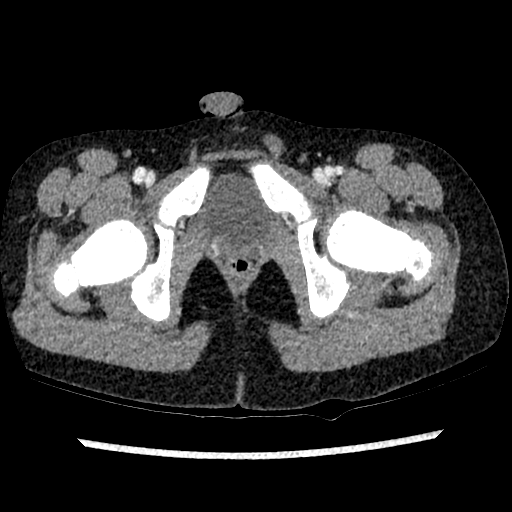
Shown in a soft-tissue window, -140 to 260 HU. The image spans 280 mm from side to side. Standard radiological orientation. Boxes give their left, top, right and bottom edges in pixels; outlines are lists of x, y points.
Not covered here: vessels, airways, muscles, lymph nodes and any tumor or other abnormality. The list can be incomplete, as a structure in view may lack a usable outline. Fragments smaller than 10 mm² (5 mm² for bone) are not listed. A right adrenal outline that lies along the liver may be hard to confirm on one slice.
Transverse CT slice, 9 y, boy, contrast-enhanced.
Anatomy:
| Label | Position |
|---|---|
| Right proximal femur | outline (116, 219) (130, 222) (143, 236) (146, 252) (140, 268) (122, 279) (92, 286) (79, 285) (69, 295) (60, 295) (53, 283) (58, 265) (67, 263) (96, 230) |
| Urinary bladder | outline (228, 174) (240, 174) (250, 178) (257, 186) (271, 215) (273, 230) (270, 236) (256, 247) (247, 249) (223, 247) (210, 241) (202, 230) (202, 209) (208, 187) (215, 178) |
| Rectum | outline (237, 256) (248, 258) (253, 263) (253, 275) (251, 279) (243, 286) (234, 285) (229, 280) (226, 273) (227, 261) (230, 258) |
| Gonad (testis) | outline (266, 133) (272, 133) (281, 138) (283, 143) (283, 150) (281, 153) (275, 153) (265, 145) (262, 136) |
| Left proximal femur | outline (349, 212) (369, 216) (424, 243) (431, 254) (431, 264) (425, 276) (416, 280) (410, 272) (403, 269) (359, 269) (334, 259) (328, 250) (328, 232) (335, 220) |
| Other bones | outline (155, 224) (173, 231) (173, 249) (169, 278) (170, 311) (166, 318) (159, 321) (153, 320) (143, 314) (131, 298) (131, 283) (134, 278) (143, 272) (149, 264) (155, 263) (159, 255) (160, 239) (155, 230); outline (198, 168) (205, 168) (208, 172) (208, 181) (205, 193) (198, 210) (189, 215) (181, 215) (175, 221) (173, 226) (162, 223) (158, 216) (161, 202) (166, 195); outline (258, 164) (267, 164) (303, 196) (311, 213) (308, 218) (316, 219) (312, 234) (315, 252) (321, 258) (325, 256) (334, 267) (345, 274) (348, 290) (337, 309) (326, 316) (315, 315) (309, 306) (305, 268) (297, 238) (299, 224) (290, 212) (276, 212) (267, 205) (252, 171) |
| Skin surface | outline (218, 92) (233, 94) (250, 108) (307, 124) (383, 130) (414, 136) (451, 155) (475, 183) (489, 207) (510, 266) (510, 298) (493, 342) (454, 367) (386, 395) (364, 401) (328, 401) (290, 411) (183, 409) (151, 405) (66, 385) (31, 370) (18, 349) (1, 298) (1, 213) (21, 164) (39, 148) (62, 138) (102, 130) (149, 130) (186, 122) (201, 111) (210, 95) |